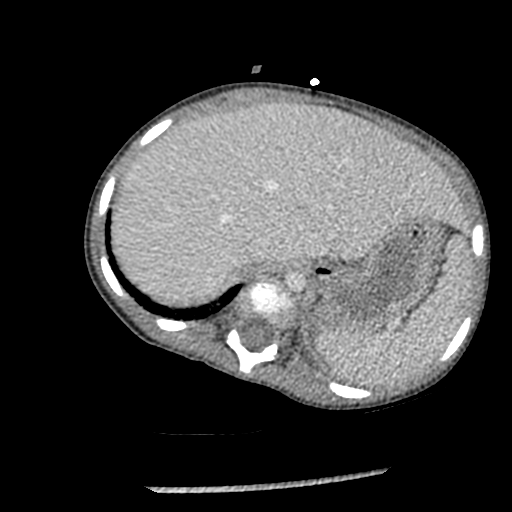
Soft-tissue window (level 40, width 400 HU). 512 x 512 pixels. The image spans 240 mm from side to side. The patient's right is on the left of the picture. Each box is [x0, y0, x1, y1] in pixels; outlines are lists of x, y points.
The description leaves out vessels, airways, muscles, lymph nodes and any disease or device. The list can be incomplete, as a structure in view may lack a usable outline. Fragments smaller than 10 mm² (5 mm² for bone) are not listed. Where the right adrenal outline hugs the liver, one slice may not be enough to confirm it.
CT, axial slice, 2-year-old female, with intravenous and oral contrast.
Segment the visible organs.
| Structure | Location |
|---|---|
| Vertebral canal | [239, 316, 275, 350] |
| Right lung | outline 111,258 122,272 143,292 159,302 172,306 200,304 215,298 233,286 237,286 239,289 232,302 224,311 211,319 204,321 184,321 161,317 147,312 128,295 114,273 110,262 |
| Liver | outline 276,104 313,104 342,110 368,120 413,145 431,158 450,179 465,211 468,232 436,217 414,216 391,228 362,258 315,253 260,257 240,266 212,295 194,304 165,303 143,291 122,270 112,242 116,199 131,165 157,141 188,123 226,112 |
| Spleen | outline 456,232 469,242 473,280 463,317 436,356 414,376 390,384 365,386 331,372 320,356 318,337 337,329 386,333 403,329 436,282 |
| Bone | [99, 178, 114, 213]; [101, 257, 122, 295]; [141, 120, 170, 144]; [158, 319, 184, 331]; outline 232,330 234,330 237,333 239,343 247,351 251,353 261,353 268,346 275,345 276,352 273,356 273,359 261,361 254,364 247,373 242,371 240,369 240,360 237,353 227,342 228,335; [252, 284, 275, 307]; [330, 383, 368, 398]; outline 467,318 469,319 469,326 461,343 452,354 447,358 442,359 441,358 453,337; [472, 225, 483, 254] |
| Body surface (skin) | outline 257,79 323,90 394,114 447,146 463,162 478,187 490,236 490,271 483,310 469,344 455,365 438,382 409,399 376,409 335,410 305,405 145,341 116,315 92,280 84,247 87,213 96,184 118,150 144,124 180,100 216,86 |